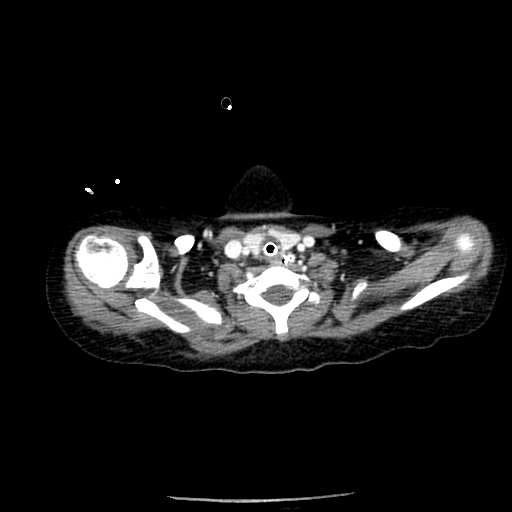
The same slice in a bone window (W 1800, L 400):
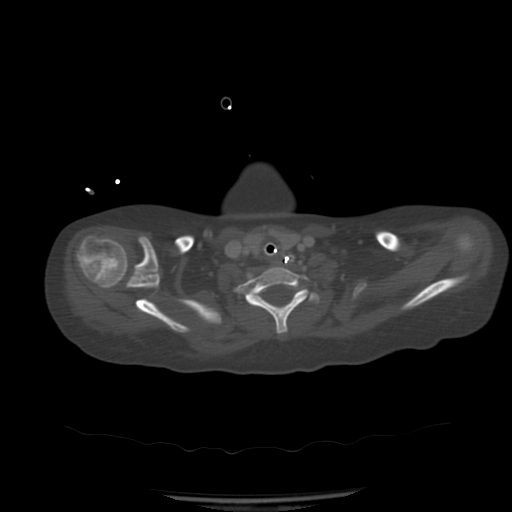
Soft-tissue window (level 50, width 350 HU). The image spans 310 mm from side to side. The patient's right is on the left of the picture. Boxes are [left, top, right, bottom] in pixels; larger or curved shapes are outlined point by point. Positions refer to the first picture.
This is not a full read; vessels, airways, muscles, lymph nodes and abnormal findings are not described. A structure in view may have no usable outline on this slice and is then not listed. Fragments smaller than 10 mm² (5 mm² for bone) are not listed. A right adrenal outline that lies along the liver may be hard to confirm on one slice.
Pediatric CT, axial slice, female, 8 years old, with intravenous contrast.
Anatomy:
Spinal canal: [262, 285, 293, 305]. Skeleton at [76, 236, 127, 287]; outline 141,236 145,236 149,240 157,258 159,274 159,283 157,287 126,286 126,283 133,274 134,266 138,264 144,257 142,245 138,240; outline 142,298 145,298 152,302 161,312 173,320 186,326 188,330 184,332 176,331 156,317 139,311 135,305 135,302 136,300; [174, 235, 194, 253]; outline 181,299 192,299 206,305 209,308 214,309 219,314 221,321 219,323 212,323 204,320 193,309 181,302; outline 276,266 286,268 300,276 304,275 307,279 300,277 298,279 297,288 301,289 303,287 309,293 313,292 319,297 317,302 315,300 311,301 309,300 310,295 308,294 305,299 290,312 286,320 287,331 282,333 276,332 275,320 270,313 263,308 251,305 246,301 243,293 234,290 238,285 248,280 248,273 253,277 257,277 267,269 with a hole 278,283 283,283 297,290 291,300 283,306 272,305 259,295 268,286; [353, 283, 365, 296]; [376, 231, 400, 251]; outline 459,276 465,277 456,285 417,305 404,309 402,308 408,301 426,286 442,279 454,278; [458, 236, 471, 249]. Outer skin contour: outline 257,167 273,172 285,186 294,205 308,214 355,217 417,205 466,208 484,214 498,227 510,250 510,261 489,317 467,334 427,347 401,349 362,363 286,373 177,371 107,361 82,349 61,330 48,306 45,275 50,252 68,226 94,214 136,205 213,214 223,206 239,180.